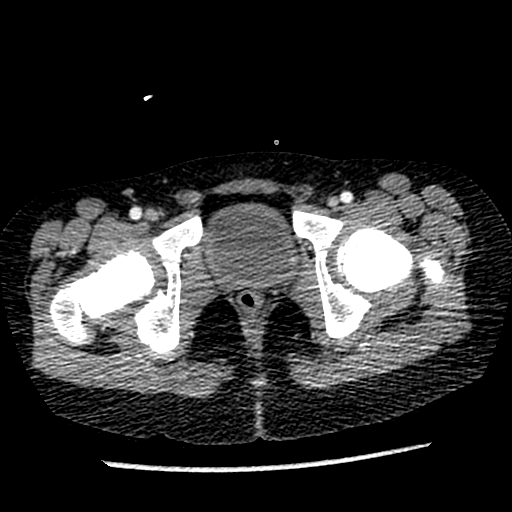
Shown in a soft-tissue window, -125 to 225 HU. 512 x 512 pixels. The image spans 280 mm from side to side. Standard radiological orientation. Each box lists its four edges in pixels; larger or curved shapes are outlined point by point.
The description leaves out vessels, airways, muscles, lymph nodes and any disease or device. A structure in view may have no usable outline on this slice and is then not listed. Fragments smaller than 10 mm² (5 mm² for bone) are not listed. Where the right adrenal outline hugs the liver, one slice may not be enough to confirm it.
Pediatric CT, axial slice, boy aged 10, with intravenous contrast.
Anatomy:
Urinary bladder: outline (246, 201) (271, 206) (287, 220) (298, 252) (297, 275) (290, 281) (265, 289) (250, 287) (222, 294) (204, 259) (205, 224) (220, 208). The rectum is at left=237, top=289, right=265, bottom=324. The right proximal femur is at outline (129, 252) (141, 255) (148, 263) (154, 281) (152, 288) (140, 297) (98, 317) (90, 317) (84, 312) (81, 324) (86, 331) (85, 339) (75, 342) (65, 338) (56, 329) (51, 318) (51, 301) (54, 295). The left proximal femur is at outline (365, 227) (381, 231) (395, 239) (409, 251) (412, 259) (412, 268) (406, 278) (372, 293) (363, 292) (351, 286) (337, 264) (338, 251) (346, 238) (353, 231); left=423, top=258, right=443, bottom=282. Other bones: outline (195, 216) (200, 220) (202, 234) (197, 243) (185, 246) (181, 250) (180, 260) (177, 263) (181, 284) (179, 294) (181, 301) (178, 305) (178, 343) (167, 353) (158, 353) (153, 351) (148, 343) (141, 342) (135, 320) (136, 314) (157, 295) (159, 290) (164, 295) (167, 293) (168, 272) (163, 264) (165, 261) (152, 241); outline (295, 211) (322, 215) (343, 223) (331, 244) (322, 248) (326, 251) (327, 273) (334, 284) (340, 284) (344, 289) (349, 289) (352, 294) (362, 297) (370, 307) (362, 315) (357, 328) (341, 338) (332, 337) (326, 331) (321, 293) (316, 287) (318, 285) (315, 266) (316, 251) (308, 238) (300, 237) (296, 233) (293, 225). Skin surface at outline (266, 150) (328, 158) (432, 162) (461, 172) (489, 196) (510, 224) (510, 298) (493, 348) (478, 378) (444, 399) (389, 423) (287, 443) (258, 441) (239, 447) (195, 447) (162, 438) (125, 439) (78, 426) (56, 413) (40, 393) (22, 359) (1, 298) (1, 227) (24, 205) (49, 192) (145, 174) (205, 156).